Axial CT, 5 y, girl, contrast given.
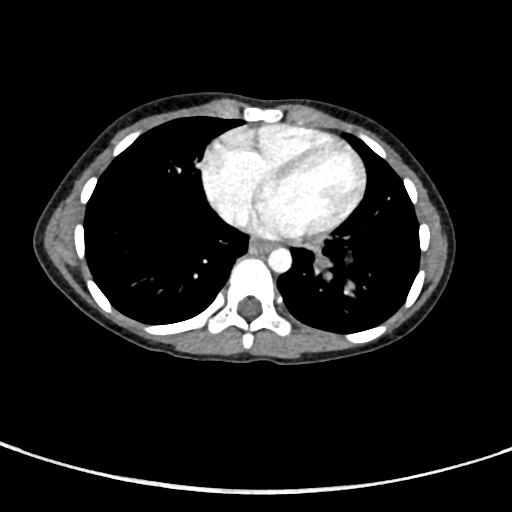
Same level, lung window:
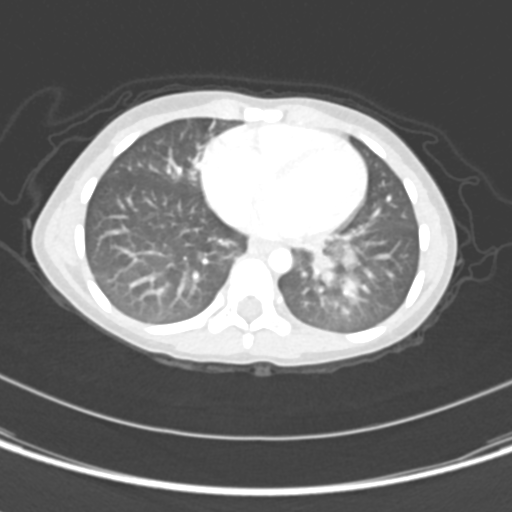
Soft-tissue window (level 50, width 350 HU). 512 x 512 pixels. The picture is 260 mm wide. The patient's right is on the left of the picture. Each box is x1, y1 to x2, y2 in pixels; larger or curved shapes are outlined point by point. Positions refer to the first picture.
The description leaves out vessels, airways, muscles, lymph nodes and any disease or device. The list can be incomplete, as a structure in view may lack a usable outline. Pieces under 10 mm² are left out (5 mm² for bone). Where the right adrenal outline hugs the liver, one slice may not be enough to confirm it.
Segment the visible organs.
Right lung: outline [181, 118, 218, 118, 238, 122, 196, 147, 189, 178, 199, 181, 206, 204, 223, 223, 247, 238, 247, 246, 242, 253, 233, 256, 225, 282, 205, 308, 186, 319, 151, 323, 121, 311, 96, 282, 86, 257, 84, 221, 96, 185, 114, 160, 143, 134] with a hole [170, 156, 182, 167, 182, 175, 178, 178, 165, 171] with a hole [122, 247, 132, 251, 138, 260, 133, 263, 120, 249] with a hole [193, 271, 200, 275, 200, 279, 191, 293] with a hole [184, 272, 186, 285, 178, 297, 177, 287] with a hole [151, 273, 156, 274, 152, 283, 129, 286, 135, 279] with a hole [166, 283, 168, 286, 159, 298, 154, 294, 140, 298, 147, 289, 156, 289]
Heart: outline [257, 124, 285, 124, 321, 130, 338, 137, 353, 149, 364, 168, 364, 185, 357, 203, 341, 223, 314, 237, 271, 240, 235, 228, 215, 211, 202, 180, 204, 154, 221, 135]
Spinal canal: x1=239 y1=298 x2=260 y2=317
Esophagus: x1=249 y1=238 x2=267 y2=249
Left lung: outline [350, 137, 360, 140, 401, 181, 417, 222, 419, 259, 403, 302, 388, 317, 372, 327, 343, 333, 299, 319, 288, 308, 278, 288, 278, 279, 293, 267, 296, 261, 293, 250, 304, 250, 311, 255, 311, 276, 320, 282, 314, 289, 320, 295, 324, 291, 323, 285, 330, 287, 334, 283, 334, 269, 339, 261, 346, 269, 359, 263, 357, 249, 350, 241, 363, 234, 365, 228, 360, 225, 348, 233, 339, 233, 364, 202, 368, 185, 366, 163, 349, 141] with a hole [348, 273, 369, 290, 358, 291, 362, 299, 357, 304, 350, 304, 341, 293, 339, 280]
Bones: x1=74 y1=225 x2=84 y2=257; x1=81 y1=178 x2=96 y2=202; x1=88 y1=281 x2=110 y2=312; x1=114 y1=132 x2=137 y2=155; outline [219, 294, 221, 294, 223, 297, 223, 303, 210, 314, 204, 323, 199, 327, 171, 334, 153, 334, 146, 330, 146, 328, 151, 326, 174, 324, 193, 318, 203, 312, 216, 299]; outline [248, 259, 259, 260, 269, 272, 272, 281, 273, 308, 276, 314, 289, 324, 289, 331, 285, 335, 280, 335, 266, 327, 250, 329, 250, 324, 263, 313, 261, 302, 252, 294, 248, 294, 239, 300, 236, 308, 236, 313, 247, 324, 246, 329, 235, 324, 228, 325, 215, 333, 209, 329, 210, 320, 228, 303, 228, 291, 234, 269, 241, 262]; x1=243 y1=334 x2=253 y2=347; x1=245 y1=108 x2=281 y2=122; x1=347 y1=326 x2=385 y2=342; x1=361 y1=135 x2=385 y2=157; x1=404 y1=179 x2=417 y2=202; x1=406 y1=271 x2=424 y2=306; x1=419 y1=224 x2=429 y2=250
Skin surface: outline [195, 92, 226, 92, 267, 99, 298, 98, 335, 104, 377, 122, 409, 150, 443, 199, 455, 239, 454, 260, 447, 283, 418, 325, 380, 348, 323, 362, 289, 365, 264, 361, 194, 360, 146, 349, 124, 339, 83, 313, 53, 284, 36, 256, 34, 232, 45, 206, 67, 172, 98, 135, 126, 112, 159, 98]